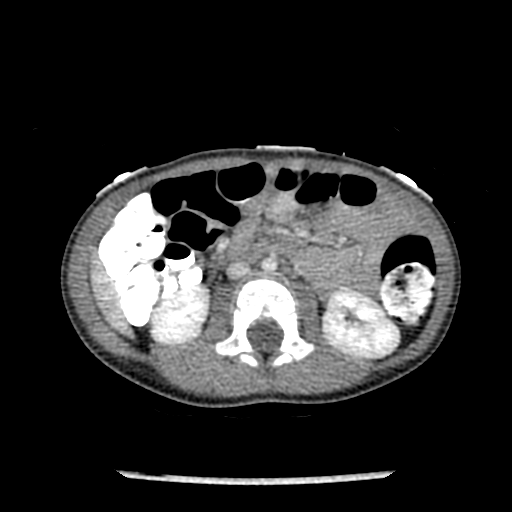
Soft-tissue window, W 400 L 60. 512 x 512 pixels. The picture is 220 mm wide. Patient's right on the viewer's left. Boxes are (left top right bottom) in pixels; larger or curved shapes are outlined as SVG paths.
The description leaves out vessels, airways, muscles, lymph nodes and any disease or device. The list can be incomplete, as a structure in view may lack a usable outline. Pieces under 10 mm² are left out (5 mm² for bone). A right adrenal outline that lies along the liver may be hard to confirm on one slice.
Axial CT image, male, younger than 2 years, with intravenous contrast.
Anatomy:
[{"structure": "liver", "location": ["outline M93 246L96 248V254L105 275L113 282L114 290L119 297V304L123 317L133 332L134 337L125 335L113 328L105 319L98 307L92 291L89 273L90 255Z"], "area": "2.9 cm²"},
{"structure": "large intestine", "location": ["outline M145 192L151 196L153 211L167 220L166 239L195 252L202 279L160 300L151 309L148 321L142 326H134L124 315L121 295L99 257V248L117 213L135 196Z", "outline M405 232L428 235L433 241L437 257V285L432 304L421 322L412 329L396 323L388 315L380 300L377 285L378 265L383 249L392 238Z"], "area": "22.9 cm²"},
{"structure": "small intestine", "location": ["outline M289 158L353 166L385 179L412 197L419 224L414 229L394 235L382 247L376 263V295L357 287L340 286L331 290L324 299H318L316 289L293 261L280 252L266 253L251 263L230 260L208 281L202 265L198 263L197 252L185 243L168 240L169 220L154 210L151 192L147 189L153 182L249 160L280 162Z"], "area": "45.5 cm²"},
{"structure": "right kidney", "location": ["outline M196 284L206 286L210 293L209 310L201 326V333L186 343L171 344L156 341L152 337L150 330V316L153 310L169 296Z"], "area": "5.0 cm²"},
{"structure": "left kidney", "location": ["outline M339 288H347L362 294L380 306L400 333L399 343L391 353L377 358L357 357L340 351L324 337L322 319L327 301L329 296Z"], "area": "7.4 cm²"},
{"structure": "bones", "location": ["outline M257 279H266L282 285L296 303L294 307L298 336L313 346V349L300 359L292 358L291 361L274 365V361L283 353L280 347L284 331L274 318L262 314L250 323L245 331L251 351H243L235 355L221 354L216 351V345L232 334L234 311L239 308L237 305L239 292L245 284Z", "(240 354 257 366)"]},
{"structure": "skin surface", "location": ["outline M273 145L310 148L389 169L409 178L429 196L449 229L460 268L457 303L439 345L412 371L382 387L348 400L311 405L191 406L145 389L109 368L79 337L68 316L61 290L64 251L86 208L106 185L127 172L167 164L201 152Z"]}]